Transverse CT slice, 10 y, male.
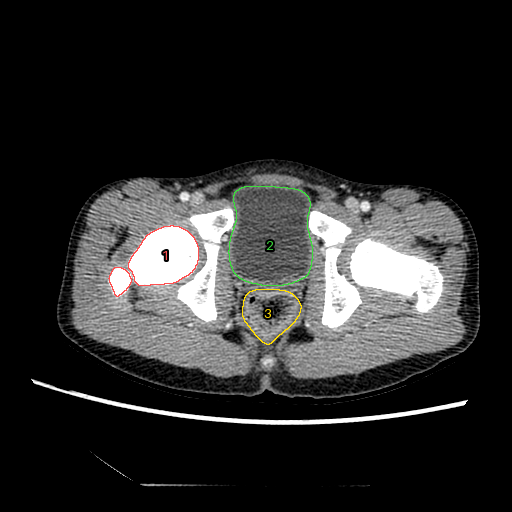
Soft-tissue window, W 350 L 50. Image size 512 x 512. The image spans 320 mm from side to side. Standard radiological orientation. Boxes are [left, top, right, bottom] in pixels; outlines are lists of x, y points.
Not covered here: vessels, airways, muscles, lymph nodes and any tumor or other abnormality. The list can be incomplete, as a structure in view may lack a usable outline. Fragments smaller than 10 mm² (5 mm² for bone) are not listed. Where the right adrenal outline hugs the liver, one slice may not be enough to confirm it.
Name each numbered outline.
1: right proximal femur
2: urinary bladder
3: rectum
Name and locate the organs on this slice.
[{"structure": "urinary bladder", "location": ["outline 244,186 294,188 308,196 307,228 312,260 305,277 283,285 261,285 245,281 233,272 228,253 236,220 233,195"]},
{"structure": "rectum", "location": ["outline 255,289 288,291 298,299 301,305 299,315 295,321 269,344 262,342 254,334 242,316 244,297 249,291"]},
{"structure": "right proximal femur", "location": ["outline 114,267 121,267 125,269 129,273 131,278 129,286 118,296 114,294 108,278", "outline 170,225 179,226 194,237 198,246 198,260 195,268 188,275 173,283 138,285 128,268 131,256 147,234"]},
{"structure": "left proximal femur", "location": ["outline 365,239 375,240 397,252 434,265 443,281 441,293 436,302 429,309 419,311 414,305 417,299 412,293 368,287 355,281 348,270 348,257 354,246"]},
{"structure": "other bones", "location": ["outline 225,208 231,209 234,220 231,227 221,235 216,244 219,247 214,283 214,304 217,313 215,319 205,321 177,297 179,288 192,280 205,265 207,255 204,243 213,243 208,239 203,239 189,219 193,215", "outline 313,211 325,214 351,230 342,243 338,242 332,246 340,250 336,259 337,272 357,290 361,303 342,324 335,328 331,328 321,321 325,297 325,251 329,247 325,245 325,241 321,237 313,233 309,228 309,216"]},
{"structure": "skin surface", "location": ["outline 261,159 299,162 368,184 422,186 450,198 468,219 477,243 479,326 471,344 451,359 378,391 334,399 295,399 271,394 251,397 206,395 161,387 110,367 63,334 58,324 57,306 68,243 81,208 97,190 126,178 182,178"]}]